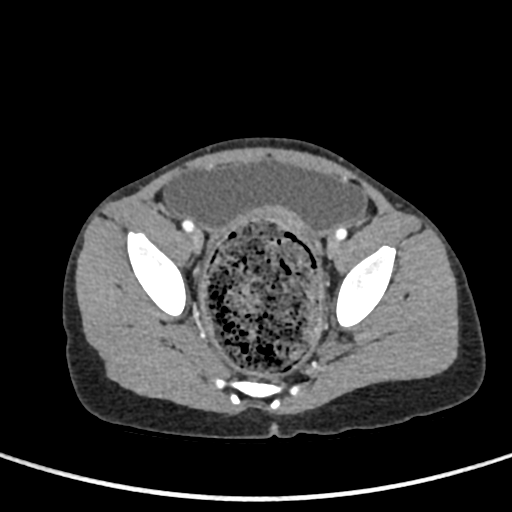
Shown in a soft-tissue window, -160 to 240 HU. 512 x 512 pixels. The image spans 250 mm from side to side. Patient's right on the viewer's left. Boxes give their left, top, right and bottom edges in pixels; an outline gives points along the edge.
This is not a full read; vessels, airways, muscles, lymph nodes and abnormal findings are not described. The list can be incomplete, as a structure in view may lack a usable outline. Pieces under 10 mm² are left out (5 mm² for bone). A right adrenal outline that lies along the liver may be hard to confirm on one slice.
Axial CT image, female aged 5, with contrast.
Anatomy:
Urinary bladder: outline (268, 157) (304, 164) (355, 184) (366, 195) (365, 209) (353, 221) (317, 234) (280, 207) (257, 208) (222, 229) (212, 230) (177, 214) (166, 202) (165, 186) (182, 172); about 25.1 cm² on this slice
Rectum: outline (255, 217) (276, 218) (298, 229) (313, 246) (322, 275) (323, 311) (315, 346) (299, 366) (271, 377) (241, 373) (221, 357) (208, 334) (199, 302) (200, 275) (210, 250) (230, 228); about 38.5 cm² on this slice
Uterus and cervix: outline (263, 208) (277, 208) (288, 212) (301, 223) (305, 229) (305, 232) (288, 221) (271, 215) (255, 215) (244, 218) (250, 213); about 1.1 cm² on this slice
Skeleton: outline (130, 232) (142, 233) (179, 271) (185, 291) (185, 303) (179, 314) (171, 315) (160, 308) (136, 277) (127, 248) (127, 238); left=216, top=380, right=224, bottom=387; left=231, top=395, right=239, bottom=403; left=233, top=382, right=279, bottom=396; left=271, top=400, right=279, bottom=408; outline (385, 245) (393, 248) (395, 255) (389, 280) (382, 296) (370, 312) (357, 323) (350, 326) (341, 325) (337, 319) (336, 306) (344, 279) (361, 261)
Outer skin contour: outline (244, 137) (291, 138) (326, 148) (412, 203) (436, 225) (461, 263) (481, 326) (485, 369) (481, 383) (470, 397) (449, 409) (389, 427) (278, 439) (205, 439) (149, 432) (105, 421) (83, 405) (70, 378) (62, 321) (65, 269) (83, 223) (100, 202) (123, 186) (194, 150)